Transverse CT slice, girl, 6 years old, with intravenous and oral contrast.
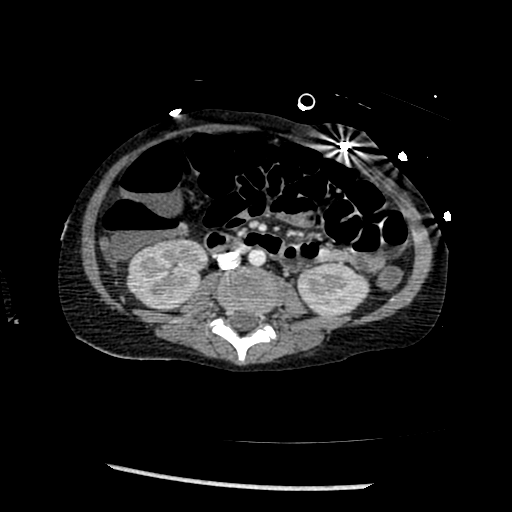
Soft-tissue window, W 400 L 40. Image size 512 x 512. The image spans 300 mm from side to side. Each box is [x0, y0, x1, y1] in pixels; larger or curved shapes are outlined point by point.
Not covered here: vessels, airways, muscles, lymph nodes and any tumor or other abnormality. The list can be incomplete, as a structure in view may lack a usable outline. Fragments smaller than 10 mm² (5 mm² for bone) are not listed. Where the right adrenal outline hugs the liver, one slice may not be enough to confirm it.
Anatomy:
[{"structure": "large intestine", "location": ["outline 195,131 255,132 267,143 277,146 285,141 298,142 317,148 359,172 348,186 339,188 320,168 306,174 297,166 286,166 266,158 256,167 238,174 235,187 229,193 211,198 197,187 197,174 192,170 191,176 184,174 179,184 183,197 180,219 188,226 188,234 146,243 110,263 100,247 100,236 110,235 102,226 101,216 118,195 123,172 139,153 150,146 169,139 185,140", "[376, 265, 403, 289]"]},
{"structure": "right kidney", "location": ["outline 171,240 189,240 197,243 205,252 205,266 198,272 199,283 195,291 185,302 173,308 151,307 128,287 130,263 139,251"]},
{"structure": "small intestine", "location": ["outline 266,161 297,169 304,176 321,172 335,189 342,192 362,177 371,180 391,206 404,211 407,216 409,233 404,251 370,275 334,259 289,271 282,263 286,246 326,240 327,236 319,228 296,226 267,216 252,219 233,229 203,227 201,220 208,203 235,192 238,178"]},
{"structure": "duodenum", "location": ["[204, 230, 284, 259]"]},
{"structure": "left kidney", "location": ["outline 327,263 343,265 363,277 368,283 365,297 349,312 333,316 321,315 312,310 298,293 297,285 302,273"]},
{"structure": "bones", "location": ["outline 217,319 220,319 223,322 223,324 227,326 239,338 249,337 259,329 263,329 266,326 269,326 274,331 275,336 273,338 270,338 267,342 258,342 251,345 246,350 244,358 241,360 239,359 238,352 235,347 225,338 212,330 213,326 210,324"]},
{"structure": "skin surface", "location": ["outline 208,108 260,112 306,123 329,122 354,128 407,177 435,215 447,249 447,281 441,309 433,326 419,340 404,347 368,351 332,363 299,369 229,371 185,360 117,357 85,343 74,333 60,304 58,260 62,231 78,195 98,167 127,140 175,114"]}]